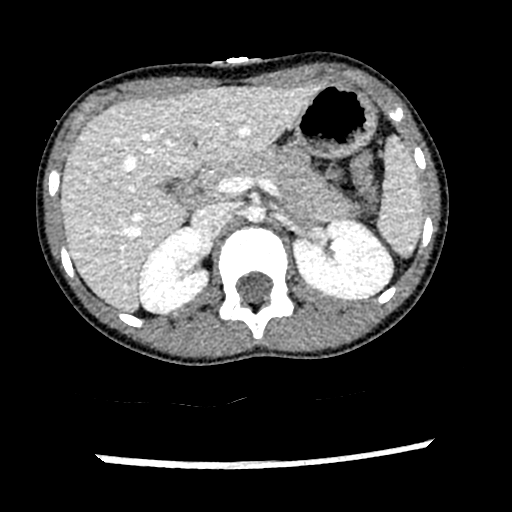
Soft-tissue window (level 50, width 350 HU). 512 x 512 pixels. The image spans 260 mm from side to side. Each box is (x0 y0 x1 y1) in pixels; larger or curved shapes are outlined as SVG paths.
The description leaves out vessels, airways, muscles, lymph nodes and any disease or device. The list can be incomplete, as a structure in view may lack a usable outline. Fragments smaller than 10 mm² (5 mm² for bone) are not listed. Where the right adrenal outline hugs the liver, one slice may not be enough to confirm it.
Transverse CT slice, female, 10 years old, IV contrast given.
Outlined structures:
| Structure | Location |
|---|---|
| Liver | outline M312 85L317 88L294 123L261 152L238 165L204 166L191 175L166 179L162 183V189L189 215L145 256L138 275L135 311L118 309L92 291L74 264L61 205L66 160L90 121L109 108L134 99H161L225 86Z |
| Right kidney | outline M186 226H195L203 234V244L195 258L194 266L196 269L207 271V281L203 289L181 307L161 314L149 311L144 308L139 296L140 275L144 263L163 239Z |
| Gallbladder | (165 182 174 190) |
| Duodenum | (171 178 190 202) |
| Pancreas | outline M273 146L278 157L309 167L350 199L357 208V216L330 221L321 219L286 203L272 180L251 173L221 178L217 187L224 198L222 201H214L195 209L185 205L182 199L185 189L203 170L238 168Z |
| Vertebral canal | (241 275 267 301) |
| Small bowel | outline M290 140L295 141L307 153L311 160L310 163L306 164L286 159L280 156L277 149Z; outline M285 207H290L303 212L320 220L322 223L317 224L309 229H304L299 226L288 215L284 209Z; (324 163 345 182) |
| Left kidney | outline M339 220L362 224L381 242L391 257V278L373 295L350 299L323 293L310 286L297 268L294 240L302 238L312 242L332 256L334 249L327 227Z |
| Stomach | outline M327 83L344 84L363 92L375 103L378 113L377 127L370 141L357 152L338 159L312 155L300 143L295 132L304 106L320 86Z |
| Large bowel | (350 149 380 216) |
| Spleen | outline M392 134L402 141L409 153L417 175L422 204L417 243L413 251L404 257L389 247L377 228L382 203L385 143Z |
| Bone | (48 171 59 195); (61 248 73 276); (119 314 141 326); outline M243 229L270 231L281 241L287 260L284 281L286 296L293 306L292 311L289 315L270 318L260 338L254 337L243 320L224 319L220 315V308L226 299L218 266L221 250L232 234Z with a hole M251 270L261 271L273 280L271 303L255 315L247 308L240 307V298L235 288L237 279Z; (378 287 395 303); (390 108 402 120); (414 148 425 168); (423 218 432 245) |
| Body surface (skin) | outline M312 51L349 56L386 77L411 103L437 148L447 181V227L439 259L418 300L398 322L371 341L345 353L313 359L253 357L212 365H185L149 357L97 330L75 309L55 280L42 251L36 222V182L40 161L48 139L66 109L94 84L135 68Z |